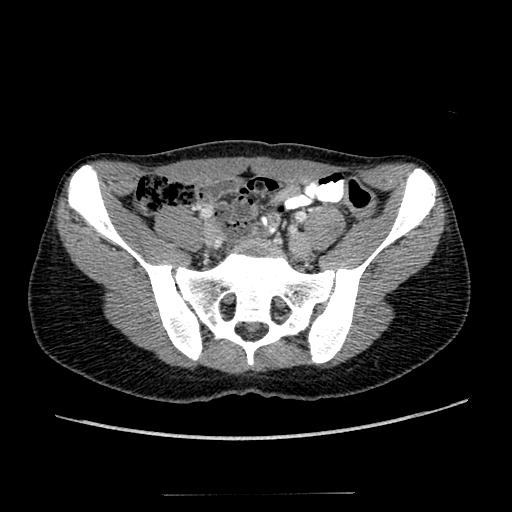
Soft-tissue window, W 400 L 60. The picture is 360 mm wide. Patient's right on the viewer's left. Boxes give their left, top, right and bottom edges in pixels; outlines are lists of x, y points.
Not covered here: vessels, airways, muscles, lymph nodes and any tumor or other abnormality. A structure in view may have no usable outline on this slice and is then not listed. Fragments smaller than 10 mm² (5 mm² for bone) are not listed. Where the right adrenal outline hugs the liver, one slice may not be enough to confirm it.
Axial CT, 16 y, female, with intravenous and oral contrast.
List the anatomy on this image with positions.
Small intestine at outline (335, 171) (340, 171) (343, 176) (339, 201) (316, 200) (290, 209) (279, 216) (276, 227) (267, 237) (228, 236) (212, 207) (204, 202) (166, 207) (149, 215) (142, 214) (133, 202) (138, 179) (144, 174) (158, 174) (185, 183) (207, 182) (234, 175) (306, 182). Large intestine: left=343, top=175, right=378, bottom=217. Skeleton at outline (85, 165) (96, 174) (104, 207) (118, 235) (146, 263) (170, 265) (173, 277) (179, 267) (198, 272) (210, 270) (233, 253) (256, 258) (282, 257) (292, 269) (304, 274) (353, 269) (360, 266) (388, 236) (396, 220) (407, 179) (414, 170) (421, 169) (431, 178) (435, 194) (432, 206) (420, 222) (383, 247) (366, 266) (359, 279) (350, 327) (341, 347) (330, 359) (320, 363) (313, 361) (308, 341) (312, 324) (324, 311) (328, 298) (313, 306) (303, 329) (256, 348) (253, 363) (249, 364) (244, 348) (229, 339) (217, 337) (187, 300) (184, 303) (198, 323) (201, 351) (193, 359) (174, 345) (163, 326) (146, 270) (126, 249) (100, 233) (68, 201) (70, 181) with a hole (231, 291) (238, 300) (236, 312) (231, 320) (223, 320) (217, 301) (221, 294) with a hole (273, 295) (282, 297) (292, 310) (287, 319) (281, 319) (277, 324) (269, 316) with a hole (242, 320) (263, 321) (269, 330) (260, 340) (245, 342) (234, 332) (235, 324). Outer skin contour at outline (221, 140) (289, 142) (358, 156) (411, 156) (426, 163) (447, 191) (469, 268) (469, 308) (455, 337) (427, 362) (385, 385) (346, 397) (313, 401) (252, 393) (192, 403) (149, 401) (94, 383) (47, 355) (32, 330) (28, 283) (52, 201) (65, 172) (78, 160) (92, 154) (154, 154).